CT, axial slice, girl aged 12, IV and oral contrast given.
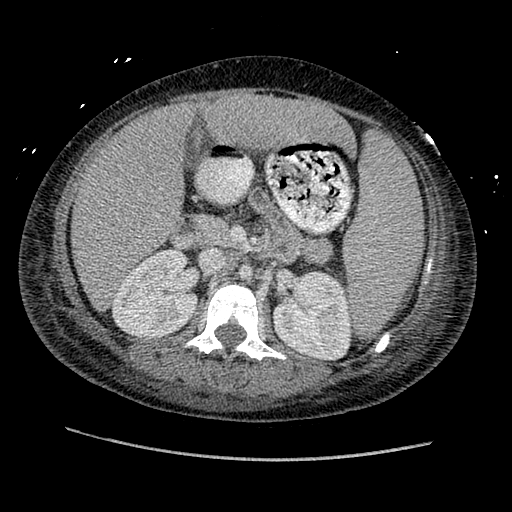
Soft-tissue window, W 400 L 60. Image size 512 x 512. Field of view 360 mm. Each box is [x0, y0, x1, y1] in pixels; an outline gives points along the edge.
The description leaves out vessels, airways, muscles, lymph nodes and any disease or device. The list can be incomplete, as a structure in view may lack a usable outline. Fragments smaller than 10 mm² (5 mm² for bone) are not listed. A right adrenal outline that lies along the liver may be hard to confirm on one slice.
On this slice:
Vertebral canal: outline 225,324 236,324 240,326 245,332 244,338 239,343 232,346 226,346 221,343 216,337 215,331 217,328
Liver: outline 234,94 296,98 332,108 353,128 358,146 356,160 352,161 341,148 318,140 266,150 249,150 225,141 211,142 208,121 200,112 194,112 183,145 183,214 179,225 126,272 115,288 109,308 97,310 81,288 71,252 74,199 85,168 115,132 151,110 177,102
Gallbladder: outline 197,113 203,118 207,125 208,141 194,169 188,171 184,167 185,144 188,131 194,116
Spleen: outline 369,128 377,128 387,134 401,149 413,170 421,197 424,242 408,299 375,339 366,344 357,338 353,328 342,242 358,205 360,142 363,132
Stomach: outline 301,143 329,146 342,160 351,181 349,211 329,233 315,235 296,226 262,185 253,186 240,202 232,205 208,201 194,187 198,163 213,145 229,144 248,152 264,152
Pancreas: outline 205,213 220,217 226,222 229,229 226,237 217,240 207,238 201,234 198,228 198,219 202,214
Duodenum: outline 188,214 195,215 196,230 200,236 200,239 198,244 194,248 190,250 182,250 173,245 172,238 179,229 183,218; outline 280,247 285,247 292,251 295,256 294,260 286,262 275,257 265,256 266,251 269,249
Small bowel: outline 255,188 261,188 277,207 281,215 304,237 312,239 327,237 331,240 334,254 325,265 315,266 305,262 294,250 283,243 274,247 270,247 265,243 264,233 269,224 248,201 250,193
Right kidney: outline 168,248 182,251 189,264 199,271 193,288 197,299 195,310 182,327 163,337 140,338 130,335 122,331 113,319 112,305 116,291 137,264 152,253
Left kidney: outline 310,271 330,275 345,294 351,340 347,352 337,359 317,359 299,353 285,344 274,328 274,307 281,300 291,297 296,291 300,276
Bone: outline 226,285 242,286 252,293 258,311 258,336 268,347 282,354 285,357 284,359 273,356 264,356 261,359 252,358 245,352 236,349 246,338 247,333 233,315 225,323 217,325 213,331 221,344 220,348 206,353 200,351 197,346 187,345 190,340 205,329 209,302 214,294; [375, 334, 388, 351]
Body surface (skin): outline 240,56 284,56 304,60 337,72 379,94 428,134 463,196 473,227 477,256 475,292 469,316 457,341 437,365 408,388 380,404 330,417 281,423 217,421 158,411 102,389 76,374 49,351 28,318 18,280 20,241 36,191 65,145 93,117 137,88 188,68